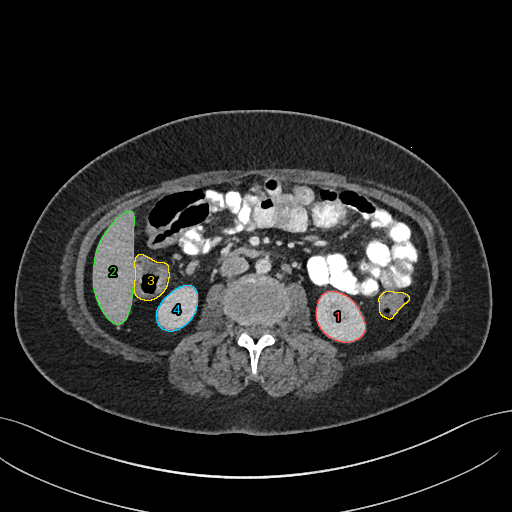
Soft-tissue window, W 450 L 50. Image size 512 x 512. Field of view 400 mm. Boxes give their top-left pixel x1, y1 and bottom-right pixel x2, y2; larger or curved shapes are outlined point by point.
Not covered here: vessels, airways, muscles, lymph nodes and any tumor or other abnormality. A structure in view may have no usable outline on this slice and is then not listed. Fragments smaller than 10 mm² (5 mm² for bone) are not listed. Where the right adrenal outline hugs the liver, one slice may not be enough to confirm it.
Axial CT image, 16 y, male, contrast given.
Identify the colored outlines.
1: left kidney
2: liver
3: large bowel
4: right kidney
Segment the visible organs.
Liver at outline [126, 211, 132, 212, 134, 216, 133, 287, 127, 317, 122, 323, 116, 324, 106, 317, 96, 299, 93, 288, 93, 265, 96, 249, 102, 236, 114, 220]; area 22.2 cm². Duodenum at outline [238, 248, 254, 249, 261, 251, 262, 253, 254, 257, 239, 252, 229, 257, 228, 256, 231, 251]; area 1.3 cm². Small bowel: outline [269, 176, 281, 180, 285, 193, 290, 192, 295, 184, 315, 190, 325, 186, 355, 190, 407, 225, 410, 240, 417, 251, 410, 284, 399, 289, 387, 289, 378, 280, 377, 293, 367, 297, 347, 293, 329, 284, 315, 285, 309, 279, 306, 263, 314, 254, 342, 252, 350, 262, 354, 262, 364, 257, 370, 239, 378, 238, 389, 247, 393, 244, 387, 229, 372, 229, 357, 211, 350, 208, 345, 210, 345, 221, 340, 225, 316, 227, 308, 210, 305, 231, 291, 232, 274, 227, 238, 231, 227, 235, 208, 252, 197, 255, 182, 251, 177, 244, 155, 249, 147, 245, 144, 231, 146, 213, 162, 195, 199, 187, 221, 192, 239, 191, 244, 195, 250, 187, 263, 185]; area 94.0 cm². Large bowel: x1=134 y1=254 x2=169 y2=300; x1=378 y1=291 x2=409 y2=319; area 12.0 cm². Right kidney at x1=156 y1=285 x2=197 y2=331; area 8.8 cm². Left kidney: x1=316 y1=291 x2=365 y2=342; area 11.9 cm². Bone: outline [243, 333, 247, 334, 252, 339, 254, 344, 256, 344, 260, 338, 266, 334, 270, 335, 274, 339, 274, 342, 272, 344, 266, 345, 262, 348, 257, 359, 255, 373, 252, 371, 250, 353, 248, 349, 238, 343, 238, 339]. Body surface (skin) at outline [223, 110, 286, 110, 358, 126, 418, 156, 455, 191, 481, 239, 491, 282, 489, 329, 479, 354, 468, 367, 415, 401, 349, 425, 295, 435, 196, 435, 159, 429, 105, 413, 60, 390, 34, 366, 16, 331, 14, 292, 24, 249, 48, 203, 79, 170, 111, 148, 163, 124].